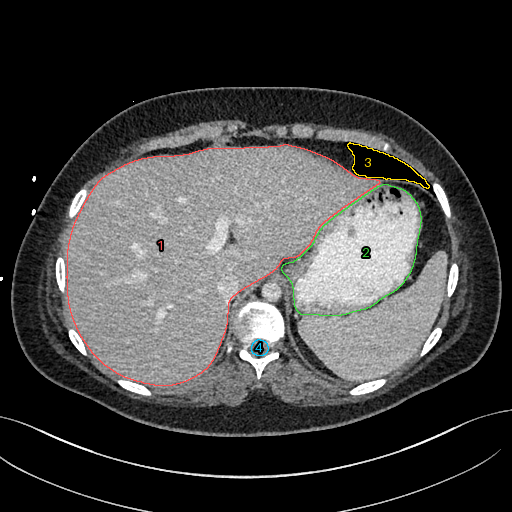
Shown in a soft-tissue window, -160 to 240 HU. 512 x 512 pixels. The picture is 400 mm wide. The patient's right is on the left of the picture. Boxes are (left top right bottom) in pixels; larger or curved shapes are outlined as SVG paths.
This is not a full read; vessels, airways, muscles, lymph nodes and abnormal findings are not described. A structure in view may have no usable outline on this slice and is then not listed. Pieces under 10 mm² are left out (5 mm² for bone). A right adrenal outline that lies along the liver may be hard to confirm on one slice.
CT, axial slice, 16 y, male, contrast given.
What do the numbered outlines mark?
1: liver
2: stomach
3: left lung
4: spinal canal
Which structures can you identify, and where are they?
| Structure | Location |
|---|---|
| Liver | outline M283 144L310 150L333 160L359 178L380 182L326 220L299 255L284 258L276 269L230 299L220 345L211 363L201 373L180 383L154 385L124 377L104 365L91 352L76 328L68 304L66 277L72 227L97 182L124 164L141 158L182 155L207 148Z; about 277.4 cm² on this slice |
| Spinal canal | (251 339 268 355) |
| Stomach | outline M382 184L405 190L419 207L421 222L410 273L396 290L365 309L341 315L300 314L294 306L292 284L282 272V265L298 258L330 219Z; about 73.4 cm² on this slice |
| Spleen | outline M439 251L447 256L441 304L419 349L393 371L365 381L346 380L333 371L300 334L298 325L306 316L345 318L387 301L410 287L430 258Z; about 55.0 cm² on this slice |
| Left lung | outline M349 142L366 146L397 158L410 166L424 178L429 187L426 188L419 183L405 179H385L382 177H366L364 175L356 174L352 169L354 156L347 146Z; about 10.5 cm² on this slice |
| Skeleton | (56 258 65 289); outline M71 330H73L81 339L85 349L84 353L81 352L70 339L69 332Z; outline M82 190L85 192V198L75 214L71 215L70 207L72 202L76 195Z; outline M121 380H126L139 384L143 386L149 393L145 395L126 389L119 383Z; (240 302 283 341); outline M242 350H245L252 357L257 359L263 358L272 353H277L278 355L275 359L269 361L264 366L261 371V374L258 376L256 369L253 365L240 356V352Z; outline M375 380H383V384L377 389L366 393L355 395L351 392L359 385Z; outline M437 328L441 331L439 338L426 352L422 353L424 344L431 333Z; outline M435 185H438L442 189L447 199L449 214H447L444 211L436 195L434 190Z; (448 265 457 294) |
| Outer skin contour | outline M235 86H301L372 98L416 120L445 147L467 177L483 209L497 249L501 275V302L495 332L485 352L472 367L384 413L344 427L285 435L219 437L160 429L123 417L51 381L28 360L12 319V275L32 217L64 165L103 124L139 102L186 90Z |